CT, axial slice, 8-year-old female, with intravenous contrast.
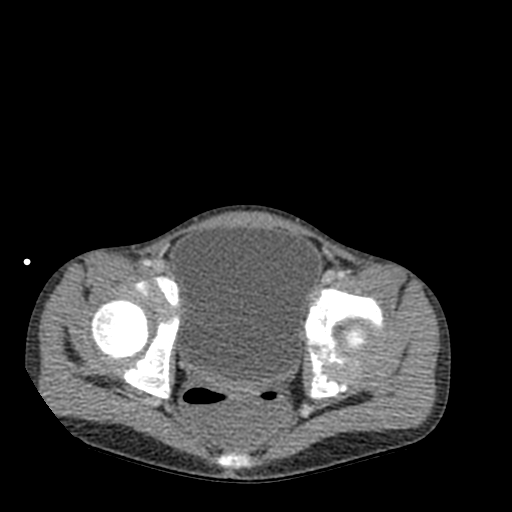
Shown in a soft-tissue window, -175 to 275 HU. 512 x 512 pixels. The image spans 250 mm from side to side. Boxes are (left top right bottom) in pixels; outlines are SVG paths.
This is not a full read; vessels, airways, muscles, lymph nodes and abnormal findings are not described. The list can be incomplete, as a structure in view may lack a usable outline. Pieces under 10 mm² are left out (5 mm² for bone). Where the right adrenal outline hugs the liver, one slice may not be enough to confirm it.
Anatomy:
Right proximal femur at outline M111 301L130 302L137 306L145 316L146 340L142 347L132 355H110L97 345L92 335L91 325L94 315L104 304Z. Urinary bladder: outline M219 225L274 228L309 240L319 253L322 269L308 302L299 363L296 371L285 379L257 382L217 378L188 373L180 362L177 344L181 291L170 252L176 241L186 234Z. Rectum: outline M192 380L232 385L288 386L291 389V414L280 428L254 449L237 450L211 445L193 432L176 410L179 388Z. Other bones at outline M176 317L179 321L178 327L168 362L169 392L165 398L158 397L133 386L126 381L123 376L126 370L137 368L136 362L145 356L157 336L158 326L161 323L170 324Z; (156 277 178 305); (219 456 232 465); outline M330 288L352 295L371 298L381 314L379 324L361 316H346L331 326L330 335L334 342L333 353L337 359L341 360L340 363L336 361L331 362L329 358L332 351L328 346L326 344L321 345L317 342H311L305 330L310 308L317 303L322 294L321 291Z; outline M312 352L317 355V358L322 363L320 373L326 376V381H334L339 387L344 385L345 389L343 391L339 390L335 395L319 398L313 397L311 395L312 381L315 376L311 359Z. Skin surface: outline M239 204L267 206L292 214L343 244L399 264L430 289L447 324L450 381L443 413L429 433L397 451L343 467L280 481L231 483L168 473L102 453L75 436L54 413L32 379L25 358L30 317L51 276L65 263L86 252L148 240L208 210Z.